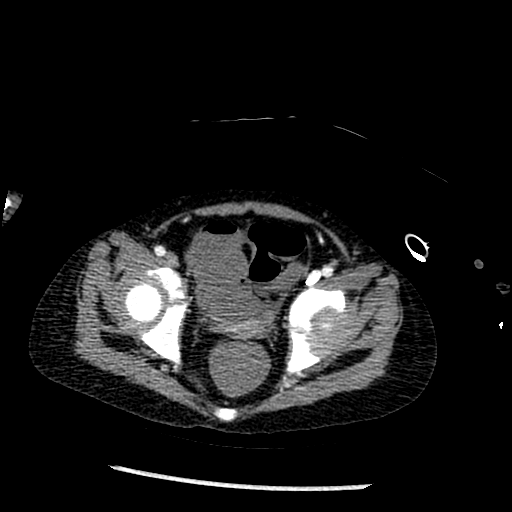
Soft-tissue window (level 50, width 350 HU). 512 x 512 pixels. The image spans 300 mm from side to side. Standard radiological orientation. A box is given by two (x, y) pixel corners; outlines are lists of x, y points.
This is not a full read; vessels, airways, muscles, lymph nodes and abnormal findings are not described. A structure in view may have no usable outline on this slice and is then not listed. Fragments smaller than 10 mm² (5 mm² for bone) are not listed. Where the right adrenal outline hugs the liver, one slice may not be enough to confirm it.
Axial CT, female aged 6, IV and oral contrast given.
Anatomy:
[{"structure": "right femoral head", "location": ["(125, 285)-(162, 322)"]},
{"structure": "large intestine", "location": ["outline (220, 218) (238, 227) (242, 239) (240, 253) (248, 265) (253, 250) (244, 237) (244, 230) (255, 220) (267, 219) (295, 226) (305, 233) (307, 243) (298, 257) (304, 270) (295, 282) (277, 293) (261, 296) (248, 280) (249, 289) (257, 300) (252, 318) (245, 322) (208, 327) (197, 302) (195, 280) (184, 261) (184, 250) (203, 224)"]},
{"structure": "rectum", "location": ["outline (223, 338) (257, 342) (265, 347) (271, 358) (272, 366) (264, 381) (243, 395) (230, 397) (223, 394) (208, 372) (209, 351) (214, 344)"]},
{"structure": "left femoral head", "location": ["(321, 316)-(336, 330)"]},
{"structure": "other bones", "location": ["outline (183, 305) (185, 305) (185, 309) (180, 320) (177, 332) (177, 350) (179, 356) (178, 360) (175, 361) (158, 353) (147, 344) (142, 339) (142, 337) (145, 333) (151, 330) (161, 321) (166, 310) (169, 307) (170, 308) (173, 306)", "outline (159, 268) (169, 268) (179, 278) (180, 284) (176, 289) (181, 291) (183, 297) (174, 297) (170, 299) (168, 290) (164, 287) (161, 278) (155, 272) (151, 275) (148, 274) (148, 271) (156, 270)", "(218, 409)-(234, 419)", "outline (293, 330) (299, 334) (305, 335) (305, 341) (309, 344) (309, 352) (318, 358) (316, 362) (301, 369) (298, 372) (288, 370) (288, 363) (291, 359) (293, 347) (291, 337) (291, 333)", "outline (311, 287) (326, 291) (339, 290) (342, 292) (344, 298) (344, 307) (342, 311) (339, 311) (334, 307) (327, 305) (313, 313) (309, 319) (310, 329) (307, 332) (303, 328) (299, 329) (297, 326) (294, 327) (290, 323) (289, 316) (291, 307) (297, 298)"]},
{"structure": "skin surface", "location": ["outline (226, 188) (286, 192) (326, 208) (411, 283) (429, 313) (437, 344) (433, 372) (415, 399) (396, 411) (367, 421) (303, 431) (240, 435) (153, 423) (59, 385) (36, 368) (28, 349) (36, 307) (56, 273) (81, 246) (173, 198)"]}]